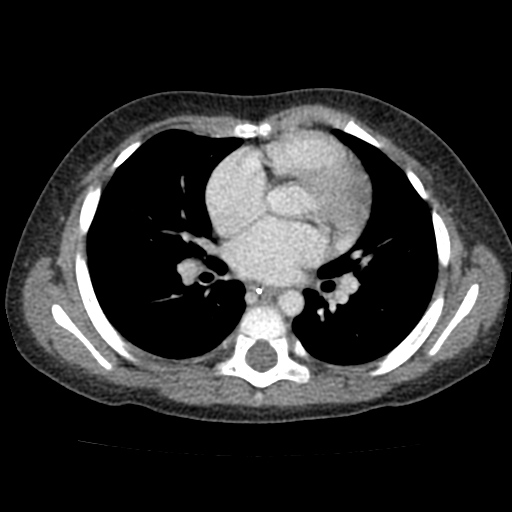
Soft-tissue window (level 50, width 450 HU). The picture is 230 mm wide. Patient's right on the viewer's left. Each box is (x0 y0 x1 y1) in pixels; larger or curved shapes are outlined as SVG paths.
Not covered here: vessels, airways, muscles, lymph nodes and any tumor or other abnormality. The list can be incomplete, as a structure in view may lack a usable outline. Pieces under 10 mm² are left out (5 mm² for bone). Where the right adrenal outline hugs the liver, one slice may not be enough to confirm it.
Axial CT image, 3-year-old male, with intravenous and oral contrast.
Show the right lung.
Outline M169 130L238 141V145L213 167L205 182L203 202L210 225L209 233L182 229L179 236L193 250L190 249L174 268L183 286H194L205 297L218 284L238 282L243 287L244 307L235 325L215 346L185 357L154 353L134 343L117 328L105 313L94 289L88 255L90 228L113 176L146 142Z; (210 258 223 269).
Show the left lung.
Outline M355 141L367 144L391 162L423 203L433 234L435 276L423 310L401 339L369 359L339 363L309 351L294 328L295 320L306 309L310 293L319 299L315 314L322 325L348 305L365 284L366 275L380 249L393 239L388 237L377 243L369 239L375 186L372 174L353 147Z.
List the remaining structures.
- Spinal canal: outline M257 343H267L275 350V361L268 368L256 369L249 363L246 358V353L249 348Z
- Heart: outline M302 129L330 134L364 167L369 177V212L365 225L344 251L318 265L301 281L275 286L247 279L237 273L223 256L221 238L206 206V185L215 168L241 146Z
- Esophagus: (253 283 277 302)
- Skeleton: outline M54 304H57L64 311L85 338L99 354L111 365L109 369L105 368L100 364L87 347L73 333L57 323L52 314V306Z; outline M78 255L85 263L93 293L102 313L123 343V348L130 356V358L122 355L114 349L101 336L92 323L84 307L77 283L76 257Z; outline M98 188L99 196L93 216L87 229L83 232L80 228V213L82 206L89 192L94 191Z; outline M137 142L138 145L136 148L121 163L114 166V163L118 156L129 146Z; outline M257 308L273 310L279 316L284 329L282 335L287 344V356L307 369L309 376L306 381L283 378L260 387L236 375L214 372L213 369L218 364L225 363L233 357L238 336L243 332L241 330L242 323L247 314Z with a hole M258 338L267 339L277 352L276 365L265 372L253 370L244 359L247 349Z; (234 124 270 137); (295 344 305 355); outline M350 121H352L370 135L379 145H375L346 131L344 128Z; outline M439 297H441L443 300L441 312L431 331L419 347L406 360L393 369L383 373L374 374L373 372L380 368L381 364L388 355L411 333L432 304Z; (408 172 426 197); outline M474 284L477 285L478 292L476 299L470 310L451 330L438 350L435 353L430 354V350L456 314L467 292Z; outline M434 212L440 217L443 222L449 238L450 255L446 264H444L440 260L438 254L436 234L433 223Z
- Outer skin contour: outline M306 88L359 92L416 118L456 154L510 231V302L493 348L476 371L438 393L404 405L323 419L226 423L177 417L137 406L101 403L64 387L27 361L16 343L4 307V286L21 234L42 190L65 155L95 123L124 104L161 92L265 94Z